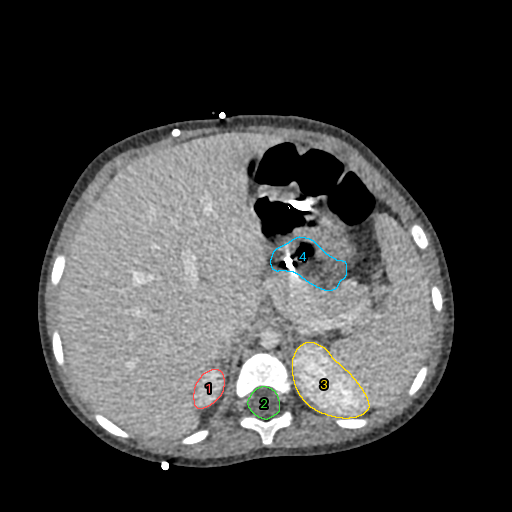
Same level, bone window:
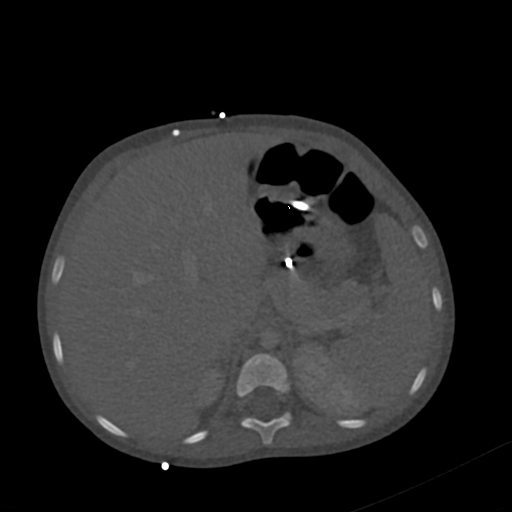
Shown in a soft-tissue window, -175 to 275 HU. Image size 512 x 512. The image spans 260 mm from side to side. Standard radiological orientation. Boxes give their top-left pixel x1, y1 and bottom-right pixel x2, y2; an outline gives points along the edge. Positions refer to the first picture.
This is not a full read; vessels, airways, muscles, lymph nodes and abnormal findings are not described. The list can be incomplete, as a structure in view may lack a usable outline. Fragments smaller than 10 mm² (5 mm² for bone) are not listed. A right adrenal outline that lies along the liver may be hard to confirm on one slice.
Axial CT image, 3 y, male, with contrast.
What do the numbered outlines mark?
1: right kidney
2: spinal canal
3: left kidney
4: small intestine
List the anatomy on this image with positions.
Spinal canal at x1=247 y1=386 x2=279 y2=419. The liver is at outline [228, 132, 282, 136, 255, 150, 244, 165, 245, 198, 264, 249, 257, 299, 248, 321, 193, 385, 192, 403, 198, 413, 195, 427, 182, 437, 142, 435, 101, 415, 84, 397, 71, 375, 59, 321, 60, 291, 67, 255, 90, 206, 122, 168, 175, 144]. The spleen is at outline [378, 213, 387, 214, 405, 229, 427, 268, 431, 283, 432, 329, 425, 360, 409, 384, 385, 405, 372, 408, 362, 385, 332, 354, 330, 346, 335, 340, 347, 338, 362, 324, 390, 289, 374, 227, 374, 216]. Stomach at outline [265, 190, 296, 194, 325, 210, 349, 234, 353, 246, 350, 256, 347, 259, 335, 257, 313, 238, 304, 235, 294, 236, 275, 247, 267, 245, 249, 203, 254, 194]. The pancreas is at outline [277, 273, 293, 274, 325, 292, 336, 290, 345, 280, 352, 278, 364, 284, 368, 291, 360, 305, 353, 311, 316, 325, 304, 326, 287, 319, 274, 308, 265, 286, 265, 280]; x1=342 y1=308 x2=372 y2=334. Small intestine at outline [299, 236, 313, 240, 330, 256, 337, 260, 345, 261, 346, 275, 335, 289, 324, 290, 309, 283, 292, 271, 276, 271, 272, 269, 270, 259, 273, 251]. The large intestine is at outline [284, 138, 309, 142, 332, 152, 363, 179, 376, 196, 377, 203, 361, 229, 347, 229, 322, 206, 297, 193, 278, 189, 246, 192, 245, 168, 250, 156]. Right adrenal gland: outline [230, 346, 229, 361, 225, 378, 224, 372, 219, 367, 213, 366, 205, 371]. Right kidney: x1=193 y1=369 x2=224 y2=408. Left kidney: outline [305, 342, 314, 342, 324, 347, 356, 380, 369, 404, 363, 414, 349, 418, 335, 417, 315, 410, 302, 399, 293, 380, 292, 358, 296, 349]. The bones are at x1=52 y1=256 x2=65 y2=284; x1=53 y1=332 x2=63 y2=363; x1=96 y1=415 x2=127 y2=437; x1=183 y1=430 x2=207 y2=444; x1=236 y1=354 x2=289 y2=396; outline [286, 412, 288, 412, 291, 417, 289, 424, 287, 426, 278, 428, 274, 432, 271, 442, 267, 444, 263, 442, 262, 436, 258, 431, 252, 428, 244, 427, 241, 424, 241, 421, 247, 417, 252, 417, 262, 422, 268, 422, 274, 418, 282, 416]; x1=337 y1=419 x2=365 y2=428; x1=409 y1=367 x2=426 y2=394; x1=411 y1=225 x2=427 y2=248; x1=432 y1=287 x2=442 y2=310. Skin surface at outline [243, 114, 297, 116, 335, 126, 363, 143, 396, 177, 429, 220, 443, 251, 453, 297, 450, 352, 439, 383, 418, 412, 391, 433, 364, 445, 334, 453, 265, 457, 213, 467, 161, 465, 103, 441, 76, 417, 58, 393, 44, 358, 38, 324, 42, 264, 54, 226, 71, 190, 87, 166, 104, 150, 129, 136, 158, 126].